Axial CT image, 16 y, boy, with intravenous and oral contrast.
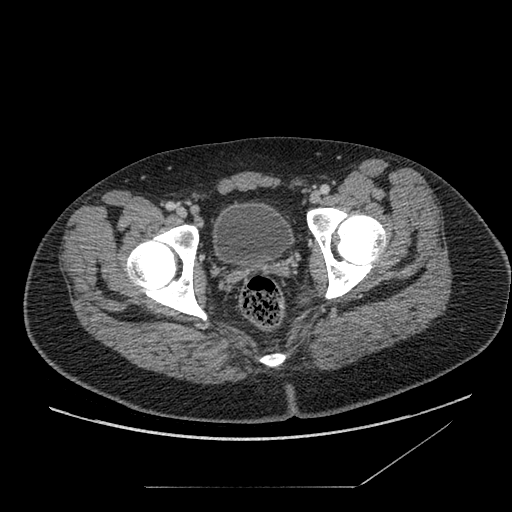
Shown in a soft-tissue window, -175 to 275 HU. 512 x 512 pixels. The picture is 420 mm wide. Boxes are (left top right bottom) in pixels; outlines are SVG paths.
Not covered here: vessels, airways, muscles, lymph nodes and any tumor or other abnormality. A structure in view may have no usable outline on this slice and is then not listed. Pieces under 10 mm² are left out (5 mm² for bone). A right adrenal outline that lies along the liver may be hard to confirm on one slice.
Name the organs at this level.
Urinary bladder, rectum, right proximal femur and left femoral head.
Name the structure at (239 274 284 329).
Rectum.
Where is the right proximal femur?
At (127 241 174 288).
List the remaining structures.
- Urinary bladder: outline M245 202L267 204L283 217L293 232V239L287 251L265 265L256 267L233 265L218 257L213 250V232L217 219L230 206Z
- Left femoral head: (336 215 386 264)
- Other bones: outline M182 225L193 226L197 231V246L191 279L193 294L205 315L204 318L164 305L151 298L145 291L147 288H162L170 281H177L182 275L183 263L178 253L171 246L167 247L153 239L172 228Z; (262 354 284 365); outline M318 208H335L344 212L349 217L340 225L338 224L331 234L330 249L333 257L339 262L345 259L358 265L369 263L371 265L368 272L354 286L336 297H328L326 295L329 283L326 263L320 246L308 226V213Z
- Skin surface: outline M264 136L319 138L378 148L421 164L457 190L478 212L510 258V292L501 325L492 341L476 356L439 379L394 397L328 417L290 419L265 425L203 423L141 413L88 391L55 371L28 338L22 304L34 252L63 210L103 178L153 154L199 144Z